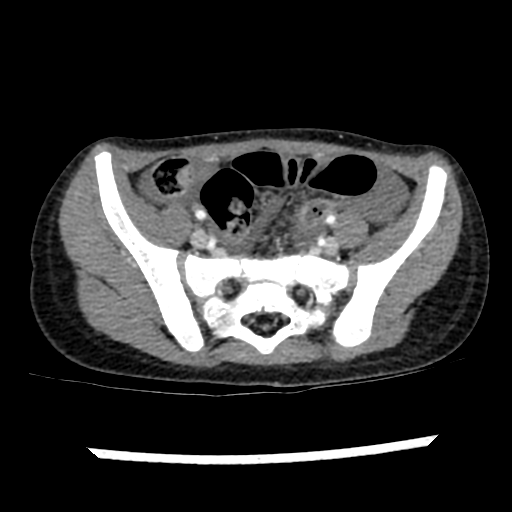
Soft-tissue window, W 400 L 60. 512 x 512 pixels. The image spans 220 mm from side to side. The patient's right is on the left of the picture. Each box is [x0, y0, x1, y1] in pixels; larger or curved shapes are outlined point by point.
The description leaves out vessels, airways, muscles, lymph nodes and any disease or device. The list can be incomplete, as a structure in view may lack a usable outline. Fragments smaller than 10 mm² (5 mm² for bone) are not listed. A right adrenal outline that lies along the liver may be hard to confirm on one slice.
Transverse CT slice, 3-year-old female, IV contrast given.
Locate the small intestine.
At [300, 198, 341, 228]; about 1.5 cm² on this slice.
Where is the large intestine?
At [151, 156, 194, 197]; outline 259,149 294,157 363,154 376,162 377,181 368,192 354,197 304,188 257,187 251,228 239,242 228,245 219,239 200,202 199,190 211,174 233,157; about 18.2 cm² on this slice.
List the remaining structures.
- Skeleton: outline 103,151 110,154 118,194 135,228 150,243 178,252 175,259 180,282 203,341 196,351 186,349 169,330 143,272 103,212 94,158; outline 310,253 345,266 348,270 347,284 331,292 331,299 326,304 319,302 314,290 306,284 295,280 286,285 287,296 298,308 311,314 318,309 324,314 324,319 319,324 310,324 303,333 287,336 269,353 262,353 232,335 221,336 215,332 222,324 211,326 204,317 204,305 210,298 216,297 227,304 234,302 247,288 246,277 225,277 215,285 212,294 201,297 194,293 185,275 184,262 189,254 207,259 273,260 with a hole 262,306 266,311 280,311 291,320 270,338 254,334 239,322 244,314 258,311; outline 432,166 440,167 446,173 443,200 435,223 384,287 375,306 369,336 357,345 340,344 333,333 334,325 353,295 358,266 374,264 388,258 408,238 422,208 429,169
- Outer skin contour: outline 286,127 324,128 388,142 428,145 446,152 460,166 483,217 489,271 485,299 477,321 453,352 422,370 374,381 328,387 231,387 164,383 99,373 69,361 49,344 36,323 30,302 31,241 48,191 81,150 110,137 171,138